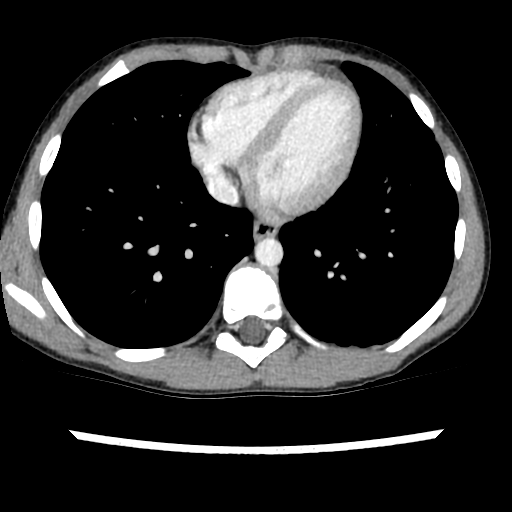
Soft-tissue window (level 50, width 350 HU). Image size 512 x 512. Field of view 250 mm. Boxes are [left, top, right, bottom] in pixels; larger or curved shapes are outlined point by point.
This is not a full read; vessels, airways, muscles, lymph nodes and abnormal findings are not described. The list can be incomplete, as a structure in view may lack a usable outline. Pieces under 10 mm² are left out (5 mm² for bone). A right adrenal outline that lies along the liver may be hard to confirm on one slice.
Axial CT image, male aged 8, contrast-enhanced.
Structures:
| Organ or tissue | Where |
|---|---|
| Vertebral canal | [240, 317, 264, 344] |
| Right lung | outline 154,62 202,65 222,62 245,71 244,75 223,82 201,98 187,120 185,143 189,164 199,175 205,191 217,203 244,210 251,217 253,244 249,252 229,268 209,318 192,335 168,345 123,347 101,339 81,325 50,280 40,254 42,191 54,167 62,137 84,103 107,84 with a hole 125,241 131,241 135,247 123,250 121,245 with a hole 155,243 161,245 160,252 153,257 146,256 145,250 with a hole 187,247 194,251 190,260 183,257 with a hole 158,268 164,276 159,284 153,282 147,290 140,288 126,297 135,287 147,283 |
| Left lung | outline 346,62 364,66 378,74 407,99 439,147 445,175 457,202 451,268 441,292 429,308 398,335 382,343 368,345 341,345 313,335 290,312 280,287 280,268 284,259 280,231 328,203 350,176 362,142 362,100 344,70 with a hole 356,248 364,251 368,258 361,260 355,254 with a hole 337,259 340,265 335,270 336,275 328,280 325,271 |
| Heart | outline 281,69 323,74 348,86 359,103 360,123 349,170 337,189 318,207 276,223 262,219 247,206 234,206 215,199 192,161 187,136 192,118 217,90 249,76 |
| Esophagus | [254, 220, 277, 241] |
| Bone | outline 8,284 12,284 32,296 41,306 44,311 44,315 42,317 37,316 17,301 6,289 6,286; [28, 202, 41, 247]; outline 57,135 59,136 59,147 57,153 50,168 44,174 42,174 39,170 41,156 49,141; outline 44,278 52,286 69,314 73,324 81,332 81,335 74,331 52,307 42,287 42,280; [99, 60, 128, 85]; [116, 348, 163, 362]; outline 277,327 285,333 283,343 265,356 255,367 249,365 237,355 220,349 216,345 216,339 219,335 221,333 226,332 231,335 242,346 252,346 258,348 263,347 267,343 272,331; outline 245,267 259,268 275,284 279,300 278,304 281,310 278,318 264,319 257,315 249,314 231,323 225,319 223,305 226,282 233,272; [296, 327, 319, 345]; outline 441,298 445,298 445,304 443,309 434,321 423,332 401,349 396,351 387,351 388,347 395,343; [410, 94, 433, 126]; [445, 155, 461, 190]; [455, 219, 465, 258] |
| Body surface (skin) | outline 168,36 213,38 242,44 299,36 332,38 366,46 405,67 427,90 459,138 485,204 490,241 489,271 479,304 465,324 448,339 389,377 344,391 298,397 186,397 162,393 62,363 18,337 1,302 1,211 26,151 54,103 86,69 123,46 |